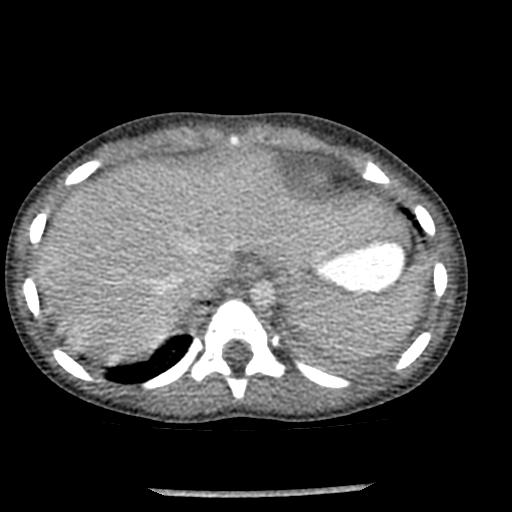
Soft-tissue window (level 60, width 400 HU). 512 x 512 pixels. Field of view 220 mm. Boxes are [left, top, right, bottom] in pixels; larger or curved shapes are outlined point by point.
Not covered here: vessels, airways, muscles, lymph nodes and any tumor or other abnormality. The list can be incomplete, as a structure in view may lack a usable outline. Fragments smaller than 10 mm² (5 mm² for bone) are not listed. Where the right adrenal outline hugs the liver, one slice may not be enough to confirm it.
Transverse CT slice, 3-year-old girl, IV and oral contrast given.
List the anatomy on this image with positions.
Liver: outline 252,148 261,149 271,156 279,186 293,202 317,208 344,207 360,200 376,202 406,222 410,246 407,248 390,235 368,235 301,265 277,271 270,270 258,256 245,254 178,327 144,357 120,365 104,365 68,347 45,313 38,282 42,242 62,204 92,178 120,166 154,160 174,169 188,169 219,162; 76.7 cm². Spinal canal: [222, 340, 251, 368]. Spleen: outline 419,256 427,257 431,264 423,314 409,336 389,354 365,356 320,349 294,328 282,306 278,284 289,271 307,270 343,290 375,295 394,285; 17.6 cm². Stomach at outline 371,238 391,238 400,242 406,249 406,262 401,274 381,291 361,293 343,289 322,277 314,269 315,263 334,252; 6.9 cm². Bones at [23, 278, 39, 315]; [29, 213, 46, 243]; [53, 349, 91, 380]; [65, 161, 99, 184]; outline 195,338 197,338 200,341 202,347 196,353 187,369 177,379 163,386 158,386 154,388 147,388 144,385 178,363 189,351; outline 230,300 240,301 252,311 266,334 268,349 275,360 284,367 281,375 273,376 261,372 248,375 246,366 253,357 253,352 250,344 240,338 231,338 223,345 221,356 230,370 226,376 218,371 212,371 198,381 191,375 193,366 206,350 204,338 213,316 223,304; [227, 378, 246, 398]; [230, 136, 237, 144]; outline 299,362 319,369 330,375 341,378 348,383 347,385 338,388 322,386 312,381 301,371 297,363; [363, 162, 389, 183]; [396, 332, 430, 369]; [415, 206, 434, 234]; [433, 263, 447, 296]. Skin surface at outline 168,112 291,112 326,118 375,140 432,187 449,210 462,241 467,265 467,296 455,338 430,376 391,401 335,419 297,423 259,419 166,423 93,405 67,392 39,369 22,345 1,293 1,287 4,288 1,255 22,202 56,163 81,144 122,123.